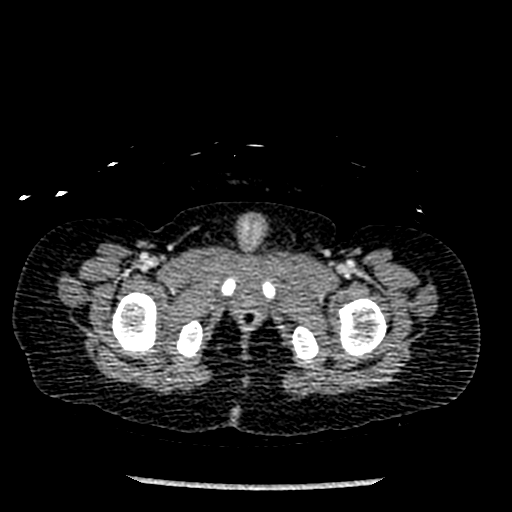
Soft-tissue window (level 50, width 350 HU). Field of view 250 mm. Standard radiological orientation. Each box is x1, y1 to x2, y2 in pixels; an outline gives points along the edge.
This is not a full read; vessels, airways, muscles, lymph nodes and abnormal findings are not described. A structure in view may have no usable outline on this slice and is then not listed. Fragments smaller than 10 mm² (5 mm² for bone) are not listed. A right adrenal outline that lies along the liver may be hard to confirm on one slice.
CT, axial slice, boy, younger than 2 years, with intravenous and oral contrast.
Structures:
[{"structure": "upper right femur", "location": ["x1=112 y1=292 x2=156 y2=351"]},
{"structure": "rectum", "location": ["x1=236 y1=309 x2=260 y2=333"]},
{"structure": "upper left femur", "location": ["x1=340 y1=298 x2=386 y2=355"]},
{"structure": "remaining bones", "location": ["x1=177 y1=321 x2=202 y2=356", "x1=222 y1=278 x2=235 y2=294", "x1=263 y1=282 x2=274 y2=297", "x1=292 y1=326 x2=318 y2=361"]},
{"structure": "body surface (skin)", "location": ["outline [231, 192, 267, 194, 313, 209, 342, 232, 375, 224, 408, 226, 434, 236, 450, 248, 469, 278, 480, 329, 477, 364, 462, 392, 439, 407, 352, 429, 254, 439, 179, 433, 141, 425, 93, 407, 58, 400, 41, 390, 32, 377, 12, 323, 20, 272, 35, 244, 50, 230, 73, 220, 127, 218, 158, 225, 197, 200]"]}]